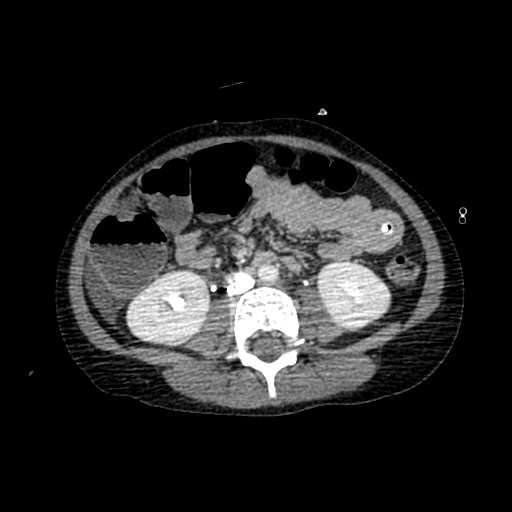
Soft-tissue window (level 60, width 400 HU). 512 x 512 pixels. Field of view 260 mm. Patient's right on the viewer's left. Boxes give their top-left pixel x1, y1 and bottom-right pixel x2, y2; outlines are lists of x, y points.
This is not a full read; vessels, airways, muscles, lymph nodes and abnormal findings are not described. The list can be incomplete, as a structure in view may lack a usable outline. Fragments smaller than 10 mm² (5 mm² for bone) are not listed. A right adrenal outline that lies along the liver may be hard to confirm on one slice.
Axial CT, female aged 5, contrast-enhanced.
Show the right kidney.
Outline [170, 271, 186, 271, 199, 276, 207, 286, 210, 301, 205, 320, 193, 336, 176, 344, 165, 345, 133, 334, 125, 314, 131, 302, 149, 284].
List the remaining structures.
- Small intestine: outline [204, 227, 208, 227, 210, 229, 211, 239, 223, 255, 222, 264, 219, 268, 212, 271, 191, 269, 177, 265, 173, 258, 174, 239, 184, 232]; outline [256, 168, 269, 180, 286, 180, 328, 200, 344, 199, 354, 194, 365, 196, 380, 208, 387, 208, 402, 218, 403, 236, 383, 253, 340, 260, 314, 252, 322, 233, 293, 234, 265, 219, 248, 234, 239, 233, 236, 223, 251, 210, 258, 195, 252, 178]; outline [260, 249, 278, 250, 294, 256, 304, 266, 304, 271, 302, 275, 296, 279, 276, 264, 269, 264, 259, 268, 252, 268, 250, 266, 250, 260, 253, 255]
- Large intestine: outline [244, 138, 267, 140, 343, 158, 359, 169, 359, 181, 346, 195, 326, 196, 305, 183, 293, 183, 289, 175, 272, 178, 266, 167, 256, 165, 249, 178, 254, 193, 243, 214, 224, 223, 189, 221, 169, 242, 167, 257, 158, 271, 120, 310, 104, 318, 84, 281, 86, 241, 97, 219, 134, 178, 154, 164, 203, 146]; outline [402, 249, 404, 249, 410, 256, 420, 269, 420, 272, 417, 279, 413, 283, 406, 285, 394, 285, 390, 281, 385, 272, 385, 265, 392, 255]
- Left kidney: outline [333, 262, 352, 262, 376, 274, 390, 293, 389, 306, 385, 312, 374, 321, 358, 328, 346, 328, 338, 324, 327, 311, 317, 285, 318, 272, 325, 265]
- Bones: outline [259, 288, 271, 288, 285, 294, 293, 303, 293, 311, 299, 324, 295, 336, 288, 336, 279, 329, 263, 330, 260, 328, 244, 340, 245, 352, 266, 363, 275, 361, 286, 352, 295, 351, 296, 353, 296, 360, 293, 364, 286, 365, 276, 372, 273, 381, 275, 395, 272, 397, 269, 394, 265, 376, 259, 370, 242, 363, 233, 330, 233, 310, 240, 302, 240, 297, 244, 292]
- Skin surface: outline [262, 118, 303, 118, 340, 132, 406, 180, 437, 213, 453, 241, 463, 275, 463, 313, 449, 352, 426, 379, 395, 395, 355, 405, 327, 405, 271, 417, 174, 411, 103, 391, 70, 355, 56, 316, 56, 272, 74, 223, 102, 185, 159, 138, 196, 124]